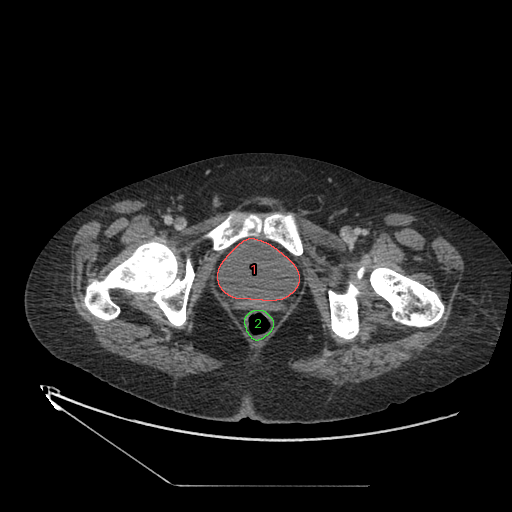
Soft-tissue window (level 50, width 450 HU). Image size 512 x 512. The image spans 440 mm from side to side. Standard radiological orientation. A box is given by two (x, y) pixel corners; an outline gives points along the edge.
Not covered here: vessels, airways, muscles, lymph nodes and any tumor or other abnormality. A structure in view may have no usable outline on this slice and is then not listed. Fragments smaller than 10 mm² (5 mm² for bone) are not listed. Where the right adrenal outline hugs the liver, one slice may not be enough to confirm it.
Axial CT image, boy aged 16, IV and oral contrast given.
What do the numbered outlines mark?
1: urinary bladder
2: rectum
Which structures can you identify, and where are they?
- Right proximal femur: outline (147, 242) (158, 242) (172, 252) (177, 265) (174, 279) (166, 287) (153, 292) (137, 292) (117, 286) (109, 287) (107, 295) (119, 308) (119, 313) (109, 319) (95, 315) (84, 302) (87, 287) (94, 281) (103, 280) (127, 260) (137, 247)
- Urinary bladder: outline (248, 238) (270, 244) (294, 264) (299, 274) (299, 282) (288, 296) (276, 300) (235, 298) (221, 289) (217, 280) (220, 264) (239, 243)
- Rectum: (244, 310)-(273, 340)
- Left proximal femur: outline (360, 266) (386, 267) (426, 286) (440, 298) (443, 304) (442, 315) (438, 320) (426, 326) (413, 326) (396, 321) (391, 316) (393, 310) (391, 305) (368, 284) (357, 278) (357, 269)
- Other bones: outline (188, 260) (194, 273) (194, 279) (186, 302) (186, 319) (180, 326) (175, 326) (170, 323) (163, 311) (156, 304) (154, 304) (155, 302) (152, 298) (158, 291) (166, 288) (176, 278) (179, 278) (180, 280) (184, 278) (186, 268) (185, 266); outline (231, 214) (240, 218) (252, 214) (257, 216) (262, 223) (269, 215) (291, 215) (302, 245) (301, 254) (293, 254) (279, 242) (266, 237) (262, 230) (257, 235) (241, 237) (221, 250) (214, 249) (213, 239) (208, 234); (328, 283)-(359, 339)
- Skin surface: outline (248, 152) (292, 154) (335, 164) (443, 206) (482, 230) (511, 262) (509, 296) (487, 362) (478, 370) (443, 387) (375, 413) (343, 421) (310, 425) (260, 423) (251, 419) (208, 421) (160, 407) (113, 387) (59, 359) (36, 338) (24, 310) (26, 282) (39, 253) (63, 224) (99, 198) (134, 182) (207, 158)